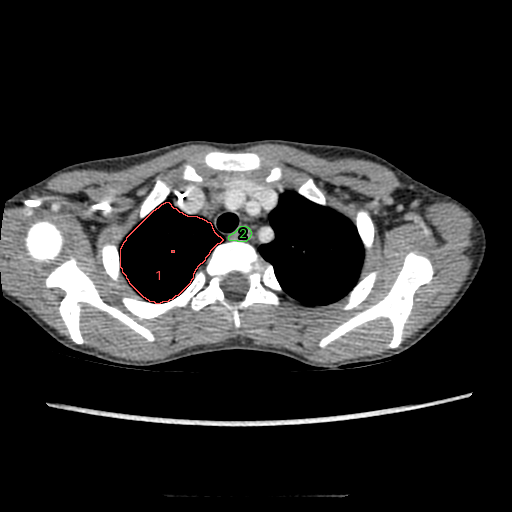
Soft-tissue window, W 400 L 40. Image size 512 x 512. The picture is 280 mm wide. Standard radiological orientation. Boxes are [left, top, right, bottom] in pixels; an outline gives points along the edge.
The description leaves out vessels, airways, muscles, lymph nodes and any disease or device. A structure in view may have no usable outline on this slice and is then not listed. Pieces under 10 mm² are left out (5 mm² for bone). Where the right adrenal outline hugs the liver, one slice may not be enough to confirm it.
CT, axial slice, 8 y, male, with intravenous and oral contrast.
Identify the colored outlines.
1: right lung
2: esophagus
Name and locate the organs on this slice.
- Right lung: outline 165,202 188,216 210,222 223,240 210,251 195,270 190,283 178,295 155,303 143,297 122,272 120,248 126,237; area 19.6 cm²
- Vertebral canal: outline 232,272 242,274 249,283 247,297 243,300 228,299 223,295 220,290 220,281 227,274
- Esophagus: [228, 226, 251, 241]
- Left lung: outline 286,192 294,192 345,217 359,236 363,248 359,274 353,286 335,301 307,305 296,299 282,288 274,266 260,253 260,247 276,237 270,224 270,213; area 24.3 cm²
- Bone: outline 41,222 47,222 54,226 61,238 61,244 53,258 35,258 28,249 27,238 29,231 32,227; outline 72,259 75,260 77,267 92,283 100,299 106,305 114,307 147,329 153,337 151,341 108,311 82,300 78,301 77,304 80,310 78,327 83,341 77,343 72,339 59,310 60,303 67,294 60,287 48,287 46,285 46,280 50,274; outline 106,247 114,247 117,250 118,269 115,279 106,272 106,269 104,267 102,252; outline 200,273 204,276 202,286 183,306 176,304 166,309 155,317 141,318 133,313 124,302 126,298 130,298 155,305 165,304 183,293; outline 158,181 162,182 169,189 169,191 162,201 142,216 140,214 141,207 153,191; [184, 166, 201, 181]; outline 214,278 218,279 218,286 223,293 223,297 220,299 216,296 211,303 208,303 197,310 194,309 191,305 192,300 199,293 202,292; outline 212,152 226,154 255,154 259,159 259,163 256,167 245,170 216,169 208,165 205,160 206,156; outline 230,242 241,242 248,244 255,252 256,258 249,264 250,267 248,271 233,269 224,274 211,275 208,273 207,267 214,251 218,246; outline 254,273 258,273 260,275 260,285 266,291 271,292 275,295 277,298 276,304 266,304 259,302 252,302 248,305 243,304 246,295 249,291 251,283 250,276; [263, 266, 279, 289]; [267, 168, 279, 181]; outline 309,179 323,195 325,199 324,203 314,201 299,191 299,189; outline 411,252 428,260 432,268 432,274 431,279 427,283 420,285 413,294 412,307 403,324 401,339 397,346 391,347 389,345 393,339 394,328 387,316 378,316 365,321 324,346 320,345 321,341 333,331 375,306 389,294 406,257; outline 371,273 375,276 368,294 357,306 347,309 346,307 350,302 352,292 355,287; outline 363,212 369,218 373,226 373,239 370,244 367,244 363,240 356,224 356,219 358,215
- Body surface (skin): outline 257,140 360,149 386,160 465,206 479,222 485,243 477,273 458,302 416,343 377,362 324,369 274,353 233,349 145,367 123,367 62,345 1,293 1,212 25,188 81,162 187,141 233,143